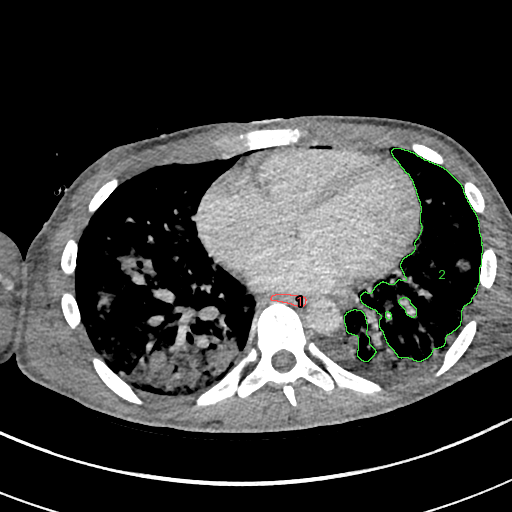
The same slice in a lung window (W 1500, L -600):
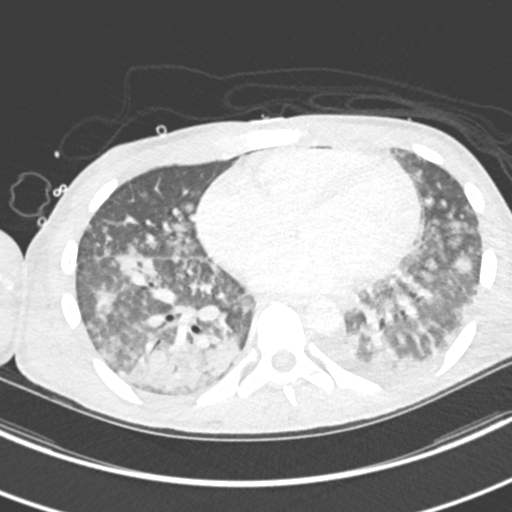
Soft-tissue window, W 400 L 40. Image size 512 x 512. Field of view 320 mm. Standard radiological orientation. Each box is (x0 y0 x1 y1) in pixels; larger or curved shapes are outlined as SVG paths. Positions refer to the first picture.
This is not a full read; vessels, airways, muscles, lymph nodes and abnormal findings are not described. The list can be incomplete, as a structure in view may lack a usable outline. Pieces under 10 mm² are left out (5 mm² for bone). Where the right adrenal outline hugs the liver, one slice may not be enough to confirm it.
Pediatric CT, axial slice, 16-year-old male, contrast given.
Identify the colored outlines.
1: esophagus
2: left lung
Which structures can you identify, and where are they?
Right lung: outline M231 158L235 159L233 164L209 185L190 218L211 259V266L224 270L253 299L245 344L241 348L237 338L228 335L226 316L215 305L199 309L175 305L172 311L179 316L173 323L177 327L173 340L159 341L150 333L133 366L128 371H115L110 366L113 354L94 347L76 299V258L84 230L108 197L125 181L142 172L156 166L200 164Z with a hole M132 249L152 260L158 282L156 286L152 282L138 286L120 269L116 258Z with a hole M202 283L212 286L208 294L199 288Z with a hole M158 286L174 293L176 299L172 305L153 297L150 290Z with a hole M102 289L115 295L108 312L96 308L97 293Z with a hole M156 314L163 315L164 321L154 328L145 322Z; about 81.0 cm² on this slice
Heart: outline M286 148L374 154L388 158L400 167L415 190L419 219L410 245L388 269L364 283L338 292H274L243 281L208 251L200 237L196 215L211 185L244 156Z; about 102.7 cm² on this slice
Esophagus: (270 294 306 306); about 1.3 cm² on this slice
Spinal canal: (272 350 293 372)
Left lung: outline M353 309L361 310L364 313L367 323L366 333L369 337V343L376 351L368 361H363L357 356L358 338L356 335L348 333L346 331L344 315L346 312Z; outline M393 148L408 150L443 167L461 184L477 216L482 242L479 283L471 301L461 311L460 325L446 336L443 346L434 348L421 361L398 357L379 327L381 316L360 300L363 292L370 293L382 281L393 284L398 279H406L400 263L414 250V242L422 227L416 190L409 175L393 157Z with a hole M403 297L416 309L413 317L399 303Z; about 56.4 cm² on this slice
Skeleton: (61 240 77 273); (61 294 79 327); outline M112 180L116 181L115 187L107 197L94 210L91 211L89 208V204L92 198L105 184Z; outline M94 359H98L101 361L127 384L140 401V403H135L124 399L112 390L103 381L96 371L93 362Z; outline M274 303H281L297 314L305 338L303 352L330 378L333 388L325 390L300 376L293 382L267 381L245 397H241L236 390L215 403L199 405L198 399L219 383L253 349L256 356L247 361L239 371L237 386L239 387L256 368L262 353L258 346L257 321L261 313Z with a hole M283 348L295 356L296 364L288 372L280 373L272 367L271 356Z; (247 129 299 149); (283 386 296 405); outline M311 343L326 357L341 368L356 376L372 382L379 387V390L371 393H364L358 392L348 387H341L328 370V367L325 362L309 349V345Z; outline M415 144L423 145L436 152L442 159L441 163L431 161L419 155L413 149V146Z; outline M472 321L475 322V332L468 346L449 368L437 375V373L444 363L447 351L462 330Z; (465 182 484 212); (480 249 496 288)
Outer skin contour: outline M311 115L373 116L421 124L453 139L481 166L511 212L510 358L425 399L376 417L281 433H193L130 423L84 407L35 383L15 364L1 362V234L20 246L27 245L51 214L64 190L96 160L118 146L205 124Z